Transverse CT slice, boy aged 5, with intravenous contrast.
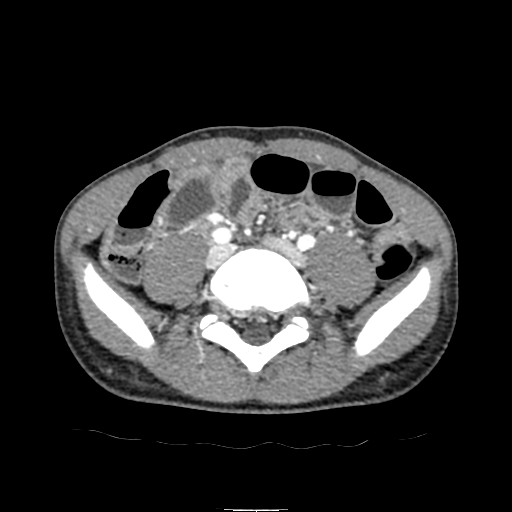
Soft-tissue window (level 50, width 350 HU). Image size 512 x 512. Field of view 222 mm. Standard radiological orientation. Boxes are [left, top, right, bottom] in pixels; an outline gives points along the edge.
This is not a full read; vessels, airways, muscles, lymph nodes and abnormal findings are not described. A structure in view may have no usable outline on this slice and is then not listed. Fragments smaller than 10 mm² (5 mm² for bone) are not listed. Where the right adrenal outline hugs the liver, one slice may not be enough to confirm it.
On this slice:
| Organ or tissue | Where |
|---|---|
| Small intestine | outline 259,152 281,153 354,174 351,215 320,228 279,227 274,223 277,213 305,202 300,197 267,198 250,224 241,224 212,211 190,225 162,235 154,234 160,215 183,174 204,164 |
| Large intestine | outline 163,168 181,169 182,172 157,216 143,259 139,282 135,285 121,283 113,278 102,264 102,240 111,221 136,184 147,175; outline 361,177 371,181 383,193 411,238 415,249 413,261 408,270 401,277 387,283 380,282 373,271 374,231 368,225 360,222 355,214 355,191 |
| Bones | outline 88,264 91,265 101,279 141,318 153,339 153,342 148,347 143,347 132,339 109,318 90,297 84,281 84,270; outline 209,314 215,315 217,322 223,322 244,342 254,346 260,346 269,342 289,324 293,324 292,319 295,317 305,319 308,336 303,341 279,351 258,371 253,372 233,352 202,335 203,330 199,325 202,318; outline 250,248 275,252 285,258 305,285 308,301 296,302 281,311 272,311 259,305 235,310 214,297 210,283 219,267 233,255; outline 422,268 427,269 430,280 429,288 423,300 380,343 369,352 360,355 355,346 358,336 368,320 376,311 405,288 |
| Skin surface | outline 214,126 299,126 331,134 416,184 441,208 456,244 458,308 453,333 443,355 419,384 397,398 372,405 288,414 247,414 125,399 102,388 83,370 66,343 55,302 54,244 64,210 82,189 105,173 177,136 |